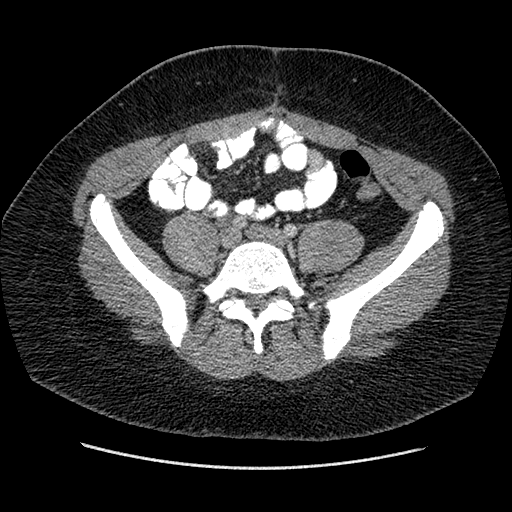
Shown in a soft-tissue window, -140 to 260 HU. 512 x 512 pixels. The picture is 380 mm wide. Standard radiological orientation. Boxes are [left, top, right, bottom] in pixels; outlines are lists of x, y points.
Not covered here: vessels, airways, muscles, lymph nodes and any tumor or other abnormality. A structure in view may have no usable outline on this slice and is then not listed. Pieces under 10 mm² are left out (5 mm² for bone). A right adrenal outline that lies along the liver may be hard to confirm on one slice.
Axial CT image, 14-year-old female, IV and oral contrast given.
Outlined structures:
The small bowel is at outline 274,118 284,121 333,167 334,186 321,205 307,211 252,219 233,212 214,216 189,208 164,210 148,197 146,187 152,173 174,148 227,140 263,120. Large bowel at outline 346,149 357,150 366,157 369,168 377,182 379,189 378,193 373,198 369,200 359,198 357,195 357,184 349,179 342,171 337,158 338,153. The bone is at outline 99,194 102,194 109,204 117,229 134,255 152,273 181,294 185,302 187,323 179,345 173,344 164,329 162,313 154,297 135,277 129,274 130,272 124,267 93,223 90,216 91,203; outline 250,242 267,243 283,254 296,283 303,291 300,296 294,296 284,285 262,293 246,292 236,287 230,287 224,291 221,297 214,301 210,300 204,288 219,275 230,253 238,246; outline 240,299 243,300 245,307 252,313 251,314 255,319 258,318 269,303 274,303 280,299 289,302 294,309 290,318 283,320 269,320 264,325 260,335 262,350 259,353 257,353 254,349 254,335 253,332 249,330 250,327 241,319 227,317 219,308 219,305 226,300 233,301; outline 428,202 434,203 441,212 442,234 399,276 363,304 352,320 350,337 345,345 335,357 326,359 322,346 323,335 330,320 327,302 342,296 342,292 348,293 366,283 390,265 408,242 418,215. Body surface (skin): outline 229,44 325,48 381,62 425,89 471,134 491,160 510,219 510,293 491,354 473,389 463,399 403,427 372,437 313,443 219,439 162,433 112,421 47,391 30,375 14,338 1,293 0,239 4,214 51,149 122,87 173,56.